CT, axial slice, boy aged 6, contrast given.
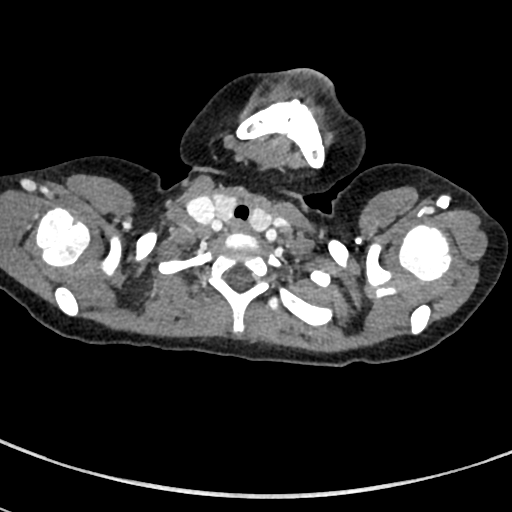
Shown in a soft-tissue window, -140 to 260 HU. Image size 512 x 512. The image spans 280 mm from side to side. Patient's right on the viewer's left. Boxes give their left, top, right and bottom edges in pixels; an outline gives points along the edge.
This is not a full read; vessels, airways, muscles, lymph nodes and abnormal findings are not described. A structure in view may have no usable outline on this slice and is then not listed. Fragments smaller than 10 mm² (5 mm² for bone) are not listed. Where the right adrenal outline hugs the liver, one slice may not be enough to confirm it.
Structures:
| Organ or tissue | Where |
|---|---|
| Vertebral canal | left=226, top=265, right=253, bottom=291 |
| Bone | left=36, top=208, right=89, bottom=266; left=55, top=287, right=77, bottom=315; outline (114, 237) (118, 239) (120, 244) (120, 256) (113, 272) (111, 274) (108, 274) (103, 269) (102, 263) (110, 252) (111, 240); left=136, top=232, right=156, bottom=260; outline (207, 252) (210, 253) (211, 258) (202, 264) (191, 265) (169, 274) (164, 274) (159, 270) (159, 265) (162, 262) (168, 262) (172, 260) (188, 260) (199, 254) (204, 254); outline (220, 256) (224, 256) (235, 261) (221, 274) (220, 277) (236, 293) (242, 294) (260, 282) (265, 282) (268, 285) (268, 287) (264, 291) (252, 298) (245, 307) (242, 319) (243, 329) (241, 331) (234, 330) (233, 310) (229, 302) (209, 281) (212, 276) (212, 266); left=226, top=234, right=256, bottom=248; outline (294, 99) (309, 110) (317, 125) (324, 150) (324, 159) (320, 167) (312, 167) (307, 162) (300, 147) (285, 133) (267, 133) (250, 139) (241, 139) (236, 133) (241, 123) (250, 116) (273, 104) (290, 102); left=245, top=257, right=266, bottom=276; left=268, top=254, right=280, bottom=266; outline (281, 288) (287, 290) (311, 305) (327, 308) (331, 311) (330, 318) (325, 323) (320, 325) (312, 325) (304, 321) (284, 305) (280, 295); left=311, top=270, right=330, bottom=287; left=328, top=240, right=348, bottom=266; outline (373, 244) (377, 244) (380, 247) (377, 259) (379, 266) (382, 269) (389, 272) (390, 274) (388, 280) (376, 286) (373, 286) (369, 282) (366, 272) (366, 259) (370, 247); left=376, top=287, right=395, bottom=297; left=400, top=225, right=450, bottom=280; left=411, top=305, right=430, bottom=333 |
| Body surface (skin) | outline (293, 68) (314, 70) (329, 81) (340, 103) (361, 126) (366, 158) (371, 163) (412, 164) (443, 176) (470, 193) (509, 237) (510, 255) (495, 285) (474, 313) (450, 336) (423, 353) (388, 363) (328, 367) (255, 361) (196, 351) (77, 341) (47, 328) (1, 292) (1, 174) (44, 168) (88, 156) (111, 156) (144, 166) (166, 181) (176, 180) (183, 172) (180, 145) (184, 132) (218, 90) (246, 74) |